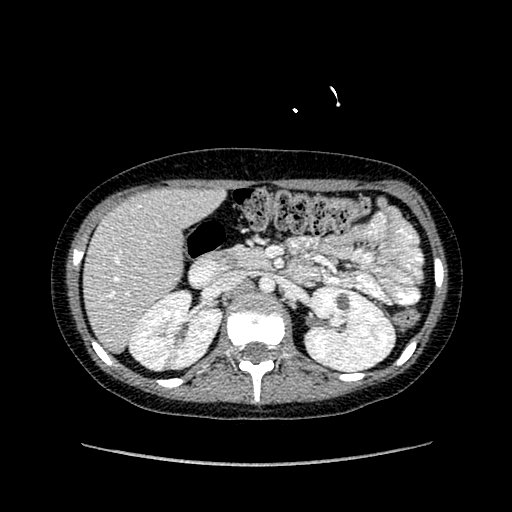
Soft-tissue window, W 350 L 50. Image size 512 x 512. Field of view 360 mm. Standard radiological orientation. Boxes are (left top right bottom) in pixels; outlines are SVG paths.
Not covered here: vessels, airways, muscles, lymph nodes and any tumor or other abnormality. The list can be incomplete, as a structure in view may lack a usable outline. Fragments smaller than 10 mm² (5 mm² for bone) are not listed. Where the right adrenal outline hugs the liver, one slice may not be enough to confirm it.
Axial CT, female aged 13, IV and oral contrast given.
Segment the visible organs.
Liver: outline M156 188H223L226 193L209 213L183 228L179 280L137 316L122 351L113 354L94 333L84 302L82 278L88 247L106 214L132 196Z
Right kidney: outline M179 290H186L191 295L186 312L188 314L192 315L204 308L219 309L222 312L219 325L206 350L191 364L164 370L146 367L129 349L130 334L140 317L154 303Z
Large bowel: outline M206 220H216L220 222L225 227L227 232V240L220 246L203 253L193 259L186 257L184 251V242L187 233L193 227Z; outline M241 187L281 189L345 198L367 196L371 199V211L341 231L330 230L323 234L293 233L279 230L273 224L263 230H253L231 196L233 189Z; (374 195 386 207); outline M403 308L416 309L420 314V319L413 326L404 331H400L395 325L392 316L395 312Z
Duodenum: outline M214 251H220L227 255L228 263L226 267L202 287H193L190 284L188 277L190 267L198 258Z
Pancreas: outline M240 247H260L263 251L264 256L270 262L269 267L267 269H256L241 268L236 266L233 263V254L235 250Z
Vertebral canal: outline M252 342H259L267 347L268 353L264 359L255 362L250 361L244 357L243 350L245 346Z
Small bowel: outline M386 205L395 206L419 237L423 277L419 286L420 297L414 305L382 303L355 289L322 281L299 280L286 273L290 259L285 246L288 237L340 234L367 221Z
Left kidney: outline M322 287H340L356 292L387 317L393 326L395 340L385 358L366 369L341 371L327 367L309 355L304 344L306 333L314 327L329 325L326 319L313 313L311 306L312 294Z
Bone: (73 250 83 264); (92 342 111 364); (157 378 182 388); outline M238 313L244 317L249 318L251 320L250 323L253 325L262 322L268 317L280 318L284 324V333L281 340L276 344H267L256 340L250 341L243 346L234 344L228 336L227 321L230 316Z; outline M242 360L249 361L253 364H258L262 361L271 360L274 365L270 370L266 371L261 377L258 401L254 399L253 381L251 374L248 371L240 369L239 367V364Z; (340 373 363 381); (397 342 415 364); (435 259 443 286)
Body surface (skin): outline M208 148L314 150L371 158L406 170L433 194L451 224L459 247L463 274L461 299L448 340L432 363L409 386L391 397L341 415L313 419L222 420L165 415L141 409L108 391L82 366L58 327L50 289L54 249L66 220L88 193L112 176L155 158Z